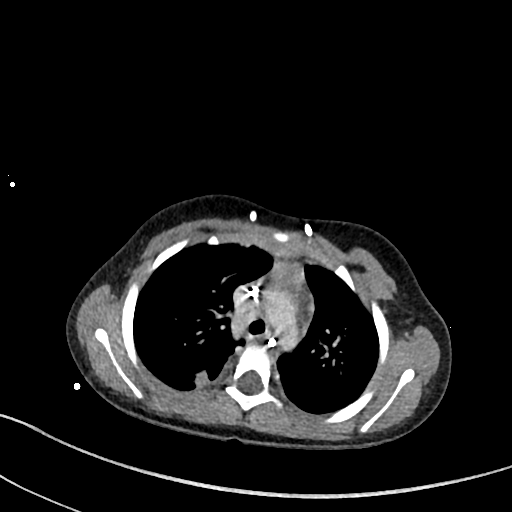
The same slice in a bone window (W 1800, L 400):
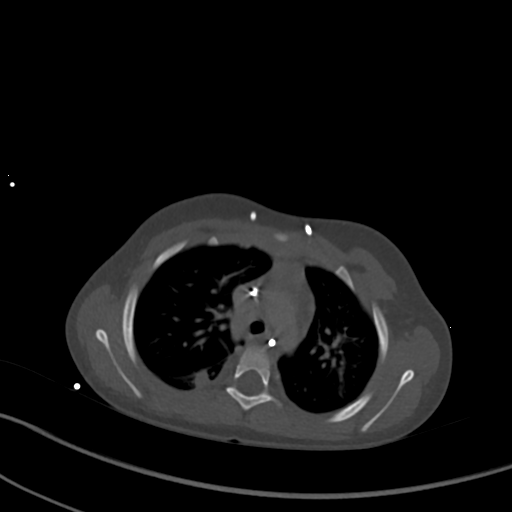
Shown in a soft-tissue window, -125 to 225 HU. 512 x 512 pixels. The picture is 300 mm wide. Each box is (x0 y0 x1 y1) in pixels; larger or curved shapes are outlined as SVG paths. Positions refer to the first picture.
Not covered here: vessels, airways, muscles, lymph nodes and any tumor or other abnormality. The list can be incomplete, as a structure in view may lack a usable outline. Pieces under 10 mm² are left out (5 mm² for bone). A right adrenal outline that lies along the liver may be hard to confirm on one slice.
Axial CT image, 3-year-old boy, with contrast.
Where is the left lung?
Outline M309 266L331 272L355 295L377 335L375 367L361 392L342 407L320 413L303 409L286 394L278 368L280 358L294 353L314 319L316 301L306 278Z with a hole M345 327L347 337L337 348L331 349L327 360H320L323 350L317 345V337L330 344Z with a hole M342 357L345 363L340 381L337 368Z; about 29.4 cm² on this slice.
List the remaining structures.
Spinal canal: (238 371 261 394)
Right lung: outline M202 244L253 247L264 252L271 264L258 277L238 283L233 288L230 307L225 309L219 303L216 308L205 309L214 320L221 321L217 326L221 331L228 329L234 343L233 350L214 377L205 367L191 374L190 388L179 389L163 381L142 360L134 340V314L140 293L152 275L179 252Z with a hole M234 271L239 273L222 286L218 284L224 275Z; about 40.4 cm² on this slice
Thymus: (268 258 303 286); about 2.7 cm² on this slice
Esophagus: outline M269 332H272L277 335L282 343L281 350L276 356L273 355L264 345L256 341L257 338Z; about 1.3 cm² on this slice
Skeleton: outline M98 329H102L106 333L109 348L114 357L115 362L122 373L138 390L140 394L139 395H137L134 392L117 370L108 350L97 338L96 331Z; outline M133 287H135L137 290L131 324V335L135 354L134 360H132L128 354L122 335V313L124 303L131 288Z; outline M180 242H184V245L179 250L167 257L158 265L154 266V262L161 253Z; (209 237 217 243); outline M230 386L234 387L242 394L247 396L257 395L265 390L273 398L278 400L281 405L278 406L272 400H270L245 409L228 393L227 388Z; outline M248 348H262L264 350V353L269 362V378L267 385H264L261 376L254 369H249L238 377H235L236 368L240 359Z; (277 234 286 241); outline M366 394L370 395L368 401L355 414L342 421L330 420L335 414Z; (337 267 354 289); outline M407 370H411L413 372L412 378L400 388L387 407L364 430L362 428L363 426L372 419L389 401L398 387L400 378L403 373Z; outline M373 306H376L378 308L383 316L387 327V350L383 358L380 351V340L372 311Z
Outer skin contour: outline M208 194L238 196L294 216L361 224L378 232L395 246L445 323L451 345V366L445 391L434 410L417 427L393 441L355 449L249 445L190 435L136 419L114 408L83 380L66 335L68 314L81 289L151 216L182 200Z